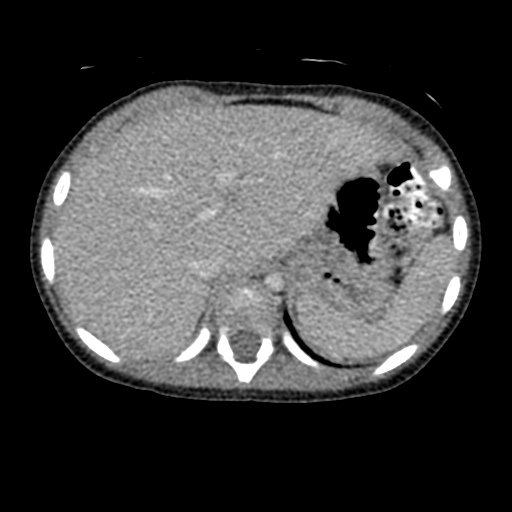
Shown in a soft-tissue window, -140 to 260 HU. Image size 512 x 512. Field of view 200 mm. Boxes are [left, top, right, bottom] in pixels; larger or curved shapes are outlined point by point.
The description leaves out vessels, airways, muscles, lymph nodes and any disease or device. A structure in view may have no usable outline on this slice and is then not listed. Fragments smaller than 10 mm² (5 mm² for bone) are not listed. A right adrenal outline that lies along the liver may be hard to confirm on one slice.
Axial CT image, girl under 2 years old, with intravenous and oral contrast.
Outlined structures:
Spinal canal: [230, 326, 259, 356]. The liver is at outline 186,105 277,105 310,109 376,130 399,146 405,155 341,177 313,224 279,256 257,264 223,262 213,277 201,313 185,343 164,357 135,357 103,342 71,312 58,284 54,240 70,194 89,163 136,121 162,110; 78.4 cm². Spleen at outline 442,234 447,235 453,244 449,277 433,309 410,338 385,353 365,358 332,355 309,338 296,309 296,299 301,292 315,294 352,318 377,320 391,305 421,251; 12.1 cm². Stomach: outline 359,172 376,174 383,183 379,233 395,276 391,300 375,318 360,318 342,311 300,282 287,268 294,251 316,230 336,186; 15.3 cm². The large intestine is at outline 402,160 409,160 414,164 430,193 445,207 443,224 432,232 430,238 405,265 393,260 386,249 381,232 382,210 389,198 384,175 390,167; 6.9 cm². Bones at [41, 239, 54, 280]; [53, 172, 69, 205]; outline 78,328 81,328 90,333 106,345 119,360 116,362 111,361 91,349 80,337 77,331; [176, 328, 209, 361]; outline 225,328 226,329 223,332 233,354 232,357 236,362 241,364 254,363 258,358 257,353 262,344 262,340 264,338 269,338 271,341 271,353 247,382 240,381 233,367 223,358 218,351 218,342 221,336 221,331; outline 286,333 296,345 316,363 315,366 304,363 290,351 284,342 284,336; [375, 345, 416, 374]; [429, 166, 450, 189]; [442, 276, 459, 311]; [453, 216, 467, 250]. Skin surface: outline 171,79 352,86 407,104 439,131 455,154 473,193 480,222 481,256 473,293 461,320 438,352 416,374 391,389 335,401 206,401 171,397 114,383 89,370 69,351 44,309 31,270 30,232 40,187 57,155 96,112 136,88.